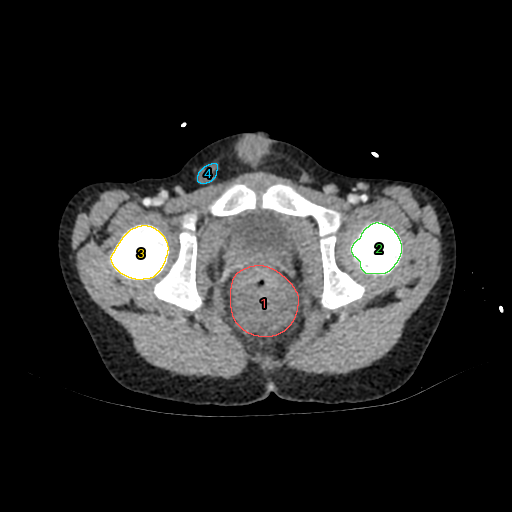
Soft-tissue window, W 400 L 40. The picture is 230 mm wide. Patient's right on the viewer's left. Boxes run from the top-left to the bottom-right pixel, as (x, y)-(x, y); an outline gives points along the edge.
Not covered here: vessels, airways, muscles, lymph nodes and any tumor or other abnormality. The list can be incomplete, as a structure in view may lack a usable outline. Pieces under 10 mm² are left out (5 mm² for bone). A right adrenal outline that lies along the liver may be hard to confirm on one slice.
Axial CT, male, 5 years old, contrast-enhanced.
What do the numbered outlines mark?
1: rectum
2: head of the left femur
3: upper right femur
4: gonad
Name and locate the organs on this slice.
Bladder: (230, 211)-(289, 254)
Rectum: outline (254, 265) (267, 266) (279, 272) (292, 284) (298, 295) (297, 311) (293, 321) (284, 331) (276, 335) (258, 336) (248, 333) (235, 322) (232, 316) (230, 307) (232, 279) (240, 270)
Prostate gland: (242, 253)-(272, 263)
Gonad: (197, 163)-(217, 183)
Upper right femur: (110, 225)-(168, 279)
Head of the left femur: (351, 222)-(401, 273)
Remaining bones: outline (184, 232) (194, 236) (196, 243) (195, 284) (201, 303) (193, 310) (182, 308) (174, 303) (160, 299) (154, 293) (156, 284) (169, 273) (178, 259) (180, 235); (182, 214)-(194, 229); (211, 185)-(255, 216); outline (279, 184) (288, 186) (309, 202) (337, 213) (339, 216) (339, 225) (335, 231) (320, 235) (318, 221) (311, 214) (298, 216) (263, 207) (263, 195) (269, 188); outline (331, 236) (335, 237) (334, 260) (336, 266) (340, 271) (348, 275) (364, 289) (361, 297) (333, 309) (326, 307) (322, 303) (324, 274) (320, 248) (320, 241)
Body surface (skin): outline (250, 132) (277, 138) (342, 174) (417, 184) (432, 192) (445, 207) (455, 239) (451, 290) (441, 319) (417, 367) (393, 392) (355, 403) (320, 404) (267, 399) (233, 407) (201, 406) (133, 391) (121, 384) (104, 364) (72, 300) (61, 269) (59, 229) (69, 202) (81, 190) (94, 184) (168, 175) (210, 144)